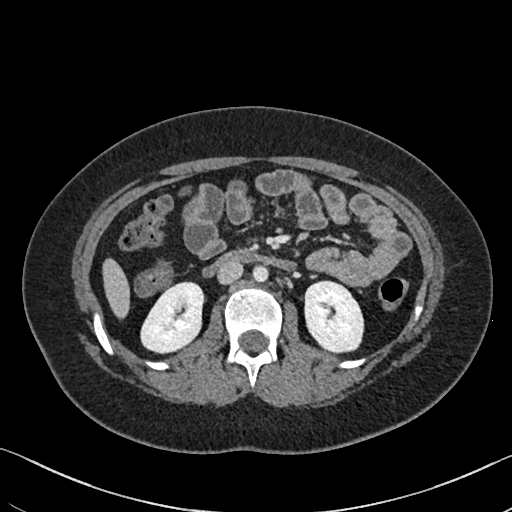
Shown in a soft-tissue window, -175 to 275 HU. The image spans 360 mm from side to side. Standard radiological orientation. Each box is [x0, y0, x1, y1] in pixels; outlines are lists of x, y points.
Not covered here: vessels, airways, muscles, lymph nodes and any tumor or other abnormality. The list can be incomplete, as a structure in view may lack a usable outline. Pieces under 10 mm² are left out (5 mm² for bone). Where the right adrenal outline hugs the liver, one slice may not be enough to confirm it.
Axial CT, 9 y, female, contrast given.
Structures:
| Structure | Location |
|---|---|
| Liver | outline 109,257 114,259 119,265 128,285 129,306 127,313 123,319 120,319 110,307 104,290 103,263 |
| Large intestine | outline 166,193 172,197 174,206 173,209 165,215 165,223 159,227 165,233 165,241 158,246 145,245 135,251 122,250 118,246 117,241 124,225 127,222 138,218 142,214 142,206 147,200; outline 156,258 162,258 170,261 174,272 173,280 171,284 163,291 150,297 140,297 134,291 135,277 138,273 151,266 155,266; [178, 184, 192, 196]; outline 392,277 399,277 405,279 408,282 408,287 402,301 397,308 393,311 386,311 383,309 382,303 378,298 378,290 380,285 386,278 |
| Right kidney | outline 181,282 193,282 203,293 201,327 189,343 175,351 161,353 151,350 143,345 140,339 140,330 161,295 |
| Small intestine | outline 233,180 238,180 246,186 244,196 251,205 251,217 247,221 235,225 229,219 227,212 222,210 217,219 216,230 218,236 227,243 227,249 218,255 200,260 196,255 190,253 184,244 182,234 185,223 182,210 198,195 201,184 210,183 224,191 229,182; outline 279,169 301,172 311,180 311,188 317,194 321,211 328,222 324,228 305,230 299,226 296,193 294,190 284,194 269,195 261,193 256,189 256,177; outline 359,193 367,194 376,203 389,207 393,212 397,229 408,235 412,241 410,251 398,264 381,279 364,288 351,287 331,274 308,269 305,264 308,257 326,246 353,250 363,256 367,256 376,247 379,240 369,233 368,228 350,208 351,197; outline 326,183 329,183 338,188 345,197 346,211 350,218 349,222 346,225 340,225 336,223 330,217 326,209 324,200 320,193 320,189 |
| Duodenum | outline 234,250 250,252 272,258 289,260 295,262 297,267 292,271 257,260 247,263 235,260 226,260 220,264 216,272 212,276 206,278 202,276 203,268 213,264 219,257 225,253 |
| Spinal canal | outline 249,330 259,331 268,340 268,345 264,350 256,352 246,350 240,346 239,335 |
| Left kidney | outline 320,281 332,281 340,284 348,290 359,306 363,318 363,335 358,347 352,351 331,352 326,350 313,338 306,326 305,292 309,286 |
| Bones | outline 96,315 99,317 101,327 111,348 111,353 109,353 103,347 96,334 94,328 94,318; [147, 362, 167, 369]; outline 244,289 257,289 266,292 272,296 281,310 281,325 275,338 276,358 269,363 263,363 258,368 253,385 250,383 247,368 240,363 228,360 231,344 230,334 226,327 226,305 233,294 with a hole 253,328 260,330 270,338 269,351 265,351 254,358 239,350 237,342 237,338 242,332; [341, 359, 363, 368]; [416, 306, 421, 316] |
| Skin surface | outline 234,106 268,106 308,112 377,134 428,166 455,193 476,221 491,264 493,291 487,327 461,377 434,405 412,420 350,445 312,453 169,451 118,435 91,419 70,400 50,370 28,323 22,297 22,273 28,244 50,202 89,162 127,136 183,114 |